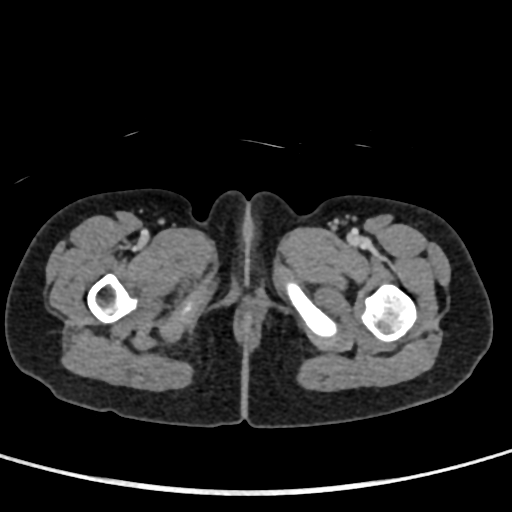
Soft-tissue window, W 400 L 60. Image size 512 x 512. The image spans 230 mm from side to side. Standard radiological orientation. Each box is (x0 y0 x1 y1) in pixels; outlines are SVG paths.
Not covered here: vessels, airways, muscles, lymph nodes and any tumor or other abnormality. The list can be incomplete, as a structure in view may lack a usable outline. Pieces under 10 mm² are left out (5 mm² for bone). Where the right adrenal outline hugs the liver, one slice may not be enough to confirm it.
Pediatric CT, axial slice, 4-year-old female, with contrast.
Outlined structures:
[{"structure": "right proximal femur", "location": ["(87 273 137 322)"]},
{"structure": "left proximal femur", "location": ["(362 284 416 341)"]},
{"structure": "other bones", "location": ["outline M290 283L295 284L304 295L334 323L335 332L332 335H319L315 333L307 325L290 298L287 288L288 284Z"]},
{"structure": "skin surface", "location": ["outline M148 188L173 192L198 208L234 192L273 194L302 209L346 195L388 198L424 208L443 219L456 232L477 269L491 307L492 334L488 348L470 376L443 399L408 413L350 426L305 431H261L244 426L186 430L141 425L112 415L75 409L27 375L13 360L1 334L2 305L30 242L55 213L91 195Z"]}]